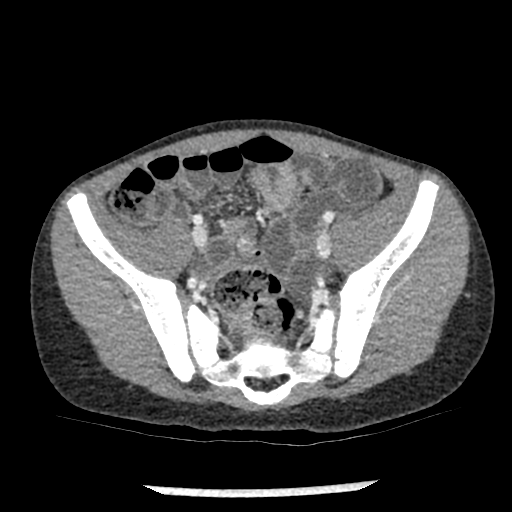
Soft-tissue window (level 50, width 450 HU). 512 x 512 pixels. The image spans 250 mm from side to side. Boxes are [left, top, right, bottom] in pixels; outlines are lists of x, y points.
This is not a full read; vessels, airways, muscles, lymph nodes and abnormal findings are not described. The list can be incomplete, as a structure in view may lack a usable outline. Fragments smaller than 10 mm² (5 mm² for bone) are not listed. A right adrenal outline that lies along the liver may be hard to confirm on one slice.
Pediatric CT, axial slice, 8-year-old female, contrast-enhanced.
Outlined structures:
Small intestine: outline 263,132 319,156 366,160 376,168 382,181 381,196 367,207 353,212 327,210 319,214 323,226 314,236 315,253 332,263 334,277 328,284 322,276 312,276 316,286 311,290 308,309 301,308 287,293 284,282 260,262 230,264 210,283 202,276 187,271 192,256 206,247 210,237 222,232 227,218 252,216 256,221 258,239 268,228 271,219 261,213 264,198 251,183 256,168 254,163 245,164 231,189 217,185 191,215 190,223 169,217 175,206 174,192 142,165 162,154 193,155 218,150. The large intestine is at outline 136,166 144,169 157,182 168,188 173,195 171,210 154,227 143,228 124,223 115,216 110,207 109,199 112,191; outline 248,263 259,264 267,268 281,282 283,291 281,293 267,291 255,291 251,293 238,305 227,321 225,321 212,301 210,288 213,282 226,269 235,265. Rectum: outline 256,293 284,296 293,303 295,307 295,320 290,333 286,337 261,337 250,342 244,342 230,331 229,322 236,310. The skeleton is at outline 78,193 85,195 101,232 125,260 145,274 169,280 175,285 186,325 187,312 192,304 215,322 219,333 215,349 219,361 231,360 249,344 260,340 262,344 268,343 289,352 286,362 297,370 304,366 300,362 302,352 314,340 316,328 310,320 319,318 327,309 334,316 331,346 326,353 331,362 330,370 314,382 298,382 278,402 258,404 250,401 237,387 219,386 208,380 188,343 187,352 195,371 189,380 182,381 168,365 135,292 92,253 78,233 66,203 with a hole 264,369 267,375 288,373 290,379 267,393 255,392 245,385 245,375 260,377; outline 424,180 438,186 428,226 417,246 386,282 358,364 349,375 341,377 334,372 340,315 339,293 348,277 370,262 394,238 404,224 419,185. Outer skin contour: outline 221,120 281,120 316,126 423,163 441,172 455,185 470,206 483,234 492,269 494,307 485,348 470,373 451,394 412,415 362,429 324,434 302,431 207,432 152,425 86,411 59,393 40,361 29,301 34,250 50,208 70,183 87,172 180,130.